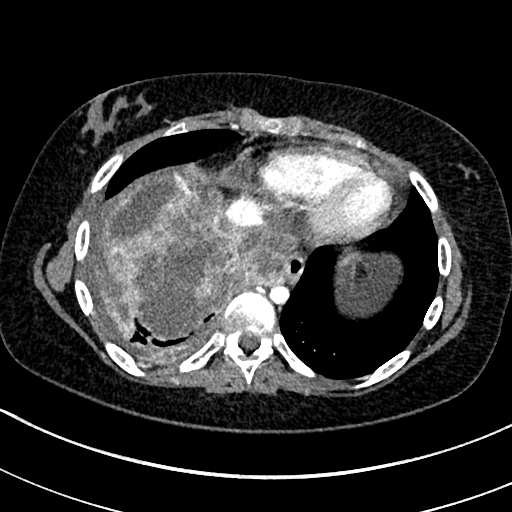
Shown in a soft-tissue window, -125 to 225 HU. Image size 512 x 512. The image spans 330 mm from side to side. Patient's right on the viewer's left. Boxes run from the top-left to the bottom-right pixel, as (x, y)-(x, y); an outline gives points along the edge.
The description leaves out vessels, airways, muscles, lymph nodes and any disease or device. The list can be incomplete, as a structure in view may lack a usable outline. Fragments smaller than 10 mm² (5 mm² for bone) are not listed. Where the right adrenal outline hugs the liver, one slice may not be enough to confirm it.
Pediatric CT, axial slice, girl aged 11, with contrast.
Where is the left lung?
Outline (414, 189) (429, 210) (437, 238) (437, 286) (421, 325) (402, 350) (369, 373) (340, 379) (315, 371) (290, 348) (280, 329) (284, 306) (309, 258) (319, 250) (334, 255) (332, 301) (341, 317) (357, 323) (377, 316) (394, 298) (404, 279) (405, 268) (396, 252) (376, 248) (372, 244) (403, 211); 56.6 cm².
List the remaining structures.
Spinal canal: (241, 334)-(257, 350)
Right lung: outline (199, 130) (228, 130) (235, 133) (237, 137) (201, 157) (147, 171) (133, 178) (116, 193) (109, 196) (106, 194) (110, 181) (121, 166) (141, 148) (160, 138); 13.0 cm²
Heart: outline (292, 142) (344, 150) (374, 166) (400, 192) (399, 206) (393, 217) (372, 233) (347, 243) (328, 245) (315, 240) (291, 210) (255, 195) (238, 174) (238, 162) (248, 148); 46.7 cm²
Esophagus: (284, 254)-(303, 278); 1.6 cm²
Right breast: outline (143, 82) (177, 86) (201, 97) (208, 105) (201, 111) (160, 124) (118, 144) (94, 169) (83, 172) (66, 170) (60, 162) (59, 143) (72, 116) (110, 91); 28.8 cm²
Left breast: outline (429, 129) (447, 130) (457, 135) (480, 155) (490, 169) (494, 178) (493, 195) (485, 215) (479, 221) (463, 223) (456, 219) (413, 156) (410, 150) (412, 136); 21.0 cm²
Bones: (75, 222)-(89, 258); (76, 281)-(91, 313); outline (116, 156) (119, 156) (121, 158) (121, 162) (118, 167) (100, 188) (93, 190) (92, 183) (98, 171) (109, 160); outline (108, 344) (114, 344) (128, 354) (133, 360) (136, 367) (141, 372) (141, 374) (135, 375) (129, 373) (114, 361) (106, 348); (166, 124)-(185, 135); outline (235, 332) (239, 333) (237, 344) (241, 350) (239, 356) (241, 360) (255, 359) (255, 352) (260, 346) (262, 339) (272, 339) (278, 334) (282, 337) (293, 354) (310, 369) (312, 375) (308, 376) (294, 369) (275, 345) (271, 347) (272, 351) (254, 370) (250, 381) (247, 381) (241, 368) (232, 357) (225, 352) (224, 344) (200, 367) (189, 371) (182, 371) (180, 369) (181, 364) (201, 349) (215, 334) (221, 334) (227, 337); (226, 292)-(273, 332); (262, 119)-(279, 132); (358, 142)-(363, 146); outline (404, 351) (408, 353) (408, 356) (405, 362) (398, 369) (379, 381) (368, 385) (363, 384) (379, 367); outline (413, 172) (420, 175) (432, 190) (437, 201) (437, 206) (433, 210) (428, 206) (418, 188) (412, 182) (410, 175); (424, 298)-(442, 328); (438, 238)-(451, 274)
Skin surface: outline (192, 72) (276, 74) (372, 90) (440, 118) (481, 153) (493, 171) (510, 211) (511, 296) (487, 363) (460, 395) (420, 413) (353, 429) (286, 435) (206, 431) (135, 417) (75, 395) (28, 372) (5, 348) (0, 338) (1, 234) (28, 173) (50, 136) (77, 108) (107, 90) (148, 78)